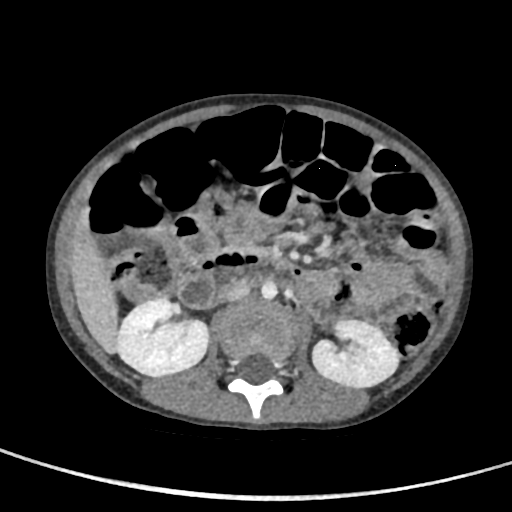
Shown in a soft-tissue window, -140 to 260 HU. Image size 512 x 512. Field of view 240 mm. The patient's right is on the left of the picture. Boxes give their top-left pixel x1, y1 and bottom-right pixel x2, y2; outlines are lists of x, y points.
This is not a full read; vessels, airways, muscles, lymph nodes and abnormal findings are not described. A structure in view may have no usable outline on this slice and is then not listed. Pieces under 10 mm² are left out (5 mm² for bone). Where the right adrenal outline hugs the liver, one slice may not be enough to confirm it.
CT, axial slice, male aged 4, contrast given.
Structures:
Spinal canal: x1=240 y1=353 x2=273 y2=382. Liver: outline [84, 207, 87, 230, 116, 305, 116, 341, 115, 350, 111, 354, 98, 343, 86, 326, 73, 287, 73, 239, 78, 217]; 8.2 cm². The pancreas is at x1=232 y1=246 x2=271 y2=254. The duodenum is at outline [224, 250, 239, 250, 283, 258, 302, 268, 305, 273, 294, 288, 282, 287, 274, 282, 259, 286, 240, 283, 229, 286, 213, 307, 197, 309, 184, 303, 177, 291, 183, 275, 201, 260]; 9.7 cm². The small intestine is at outline [379, 144, 403, 154, 423, 172, 439, 198, 441, 224, 438, 246, 447, 265, 442, 296, 428, 298, 380, 322, 346, 317, 320, 323, 301, 303, 298, 289, 309, 271, 325, 270, 335, 265, 323, 254, 348, 228, 343, 221, 339, 220, 333, 231, 309, 236, 307, 222, 293, 216, 280, 230, 261, 241, 241, 245, 224, 242, 216, 251, 194, 261, 187, 258, 173, 235, 172, 220, 180, 213, 196, 214, 213, 230, 225, 227, 236, 217, 240, 202, 253, 200, 259, 190, 318, 158, 346, 172, 362, 173]; 54.9 cm². Large intestine at outline [264, 103, 306, 111, 368, 134, 375, 140, 375, 146, 367, 165, 362, 171, 353, 172, 318, 156, 268, 185, 249, 187, 224, 175, 211, 161, 215, 176, 207, 188, 219, 188, 232, 197, 232, 219, 221, 227, 213, 227, 199, 214, 197, 202, 190, 208, 167, 215, 165, 219, 169, 223, 171, 237, 185, 260, 175, 291, 171, 296, 155, 296, 140, 302, 128, 299, 112, 285, 90, 233, 87, 209, 91, 206, 89, 196, 97, 179, 115, 163, 129, 164, 140, 142, 166, 128, 184, 126, 195, 133, 197, 124, 212, 115]; outline [432, 299, 442, 299, 445, 301, 445, 305, 431, 334, 424, 344, 411, 357, 404, 359, 399, 355, 392, 342, 389, 331, 390, 320, 394, 316, 411, 310]; 60.0 cm². The right kidney is at outline [155, 298, 163, 298, 173, 304, 173, 312, 167, 320, 169, 324, 196, 319, 203, 322, 208, 331, 205, 353, 197, 363, 162, 376, 148, 375, 136, 370, 121, 357, 117, 346, 118, 332, 124, 318, 140, 304]; 11.3 cm². Left kidney: outline [352, 319, 377, 328, 397, 355, 398, 362, 393, 373, 376, 384, 351, 386, 334, 381, 318, 371, 312, 360, 314, 346, 321, 340, 334, 342, 337, 353, 348, 346, 350, 340, 338, 338, 334, 327, 339, 321]; 9.0 cm². Bones at outline [235, 379, 242, 379, 253, 386, 261, 385, 273, 379, 279, 383, 282, 388, 282, 392, 280, 394, 268, 395, 262, 402, 259, 410, 259, 417, 255, 418, 253, 416, 252, 409, 247, 398, 242, 393, 233, 392, 228, 388, 228, 385]. The skin surface is at outline [234, 94, 317, 98, 376, 118, 403, 134, 431, 159, 464, 209, 473, 245, 473, 279, 461, 329, 441, 362, 409, 395, 366, 422, 332, 430, 248, 431, 193, 425, 156, 415, 127, 403, 102, 385, 73, 355, 55, 325, 46, 289, 46, 240, 54, 211, 75, 176, 108, 143, 144, 120, 186, 102].